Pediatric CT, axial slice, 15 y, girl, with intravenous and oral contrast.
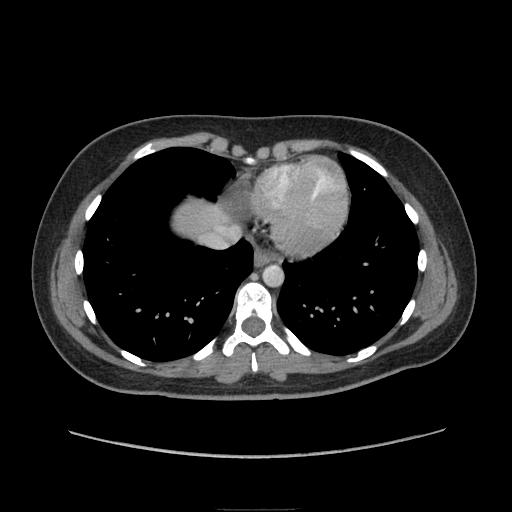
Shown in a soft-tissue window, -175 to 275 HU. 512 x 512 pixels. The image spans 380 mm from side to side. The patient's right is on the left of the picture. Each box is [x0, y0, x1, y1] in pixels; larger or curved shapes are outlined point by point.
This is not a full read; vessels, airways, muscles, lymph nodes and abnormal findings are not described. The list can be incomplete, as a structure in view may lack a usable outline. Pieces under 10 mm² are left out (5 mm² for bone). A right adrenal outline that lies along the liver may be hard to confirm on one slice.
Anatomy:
Right breast at outline 145,117 150,117 157,123 157,130 153,135 122,157 84,197 73,201 66,201 61,197 62,176 85,146 115,128; 18.9 cm². The right lung is at outline 167,148 196,148 219,156 229,162 235,174 213,199 185,191 167,209 166,231 177,240 211,250 226,250 244,240 253,255 251,271 237,286 231,308 217,333 193,353 176,359 153,361 116,344 100,324 84,282 83,249 88,223 108,189 137,160 with a hole 185,315 194,319 191,325 183,318; 129.9 cm². The liver is at outline 188,197 203,198 225,209 241,230 238,239 226,248 214,248 201,245 191,239 183,238 173,233 167,223 169,214 181,200; 15.1 cm². Heart: outline 310,153 334,159 343,170 350,192 347,220 337,236 313,255 295,260 272,257 255,246 240,224 230,198 232,183 239,174 255,165; 54.7 cm². Spinal canal at outline 250,317 256,317 263,322 262,330 254,336 243,329 243,323 246,319. The esophagus is at [256, 265, 264, 273]. Left lung at outline 340,153 366,164 387,183 413,225 418,251 415,284 398,319 368,345 350,353 334,355 316,351 297,337 278,312 278,297 286,278 283,264 311,260 334,242 348,223 352,192 338,157 with a hole 318,304 324,309 323,313 313,308; 89.1 cm². Left breast at outline 381,127 392,128 411,138 435,160 453,193 454,200 449,209 439,212 427,207 371,153 368,148 369,138; 20.2 cm². Bones at [74, 251, 83, 273]; [83, 301, 94, 322]; [85, 196, 100, 219]; [122, 351, 143, 365]; [135, 144, 153, 157]; outline 212,341 213,343 211,347 211,353 204,358 197,360 194,356; outline 249,283 259,285 269,294 271,299 270,326 272,331 287,346 289,350 286,354 280,353 267,341 255,345 241,341 234,346 230,355 226,355 223,352 226,341 235,331 238,306 237,295 239,291 with a hole 253,308 265,322 265,329 254,338 241,329 242,321 251,314; [251, 354, 257, 371]; outline 286,330 289,330 307,349 309,352 307,355 301,354 293,348 289,342 289,336; outline 371,346 373,346 375,350 367,357 357,361 348,361 350,358 356,358 360,351; outline 352,151 358,152 372,159 384,169 386,174 383,175 365,161 353,155 351,153; [401, 300, 414, 323]; [405, 204, 418, 222]; [418, 250, 426, 270]. The skin surface is at outline 180,114 252,118 298,114 345,116 384,124 419,143 448,179 473,244 475,298 469,321 456,343 430,363 344,391 292,399 185,399 124,393 97,385 74,370 48,338 34,302 32,255 46,205 70,162 92,140 141,117.